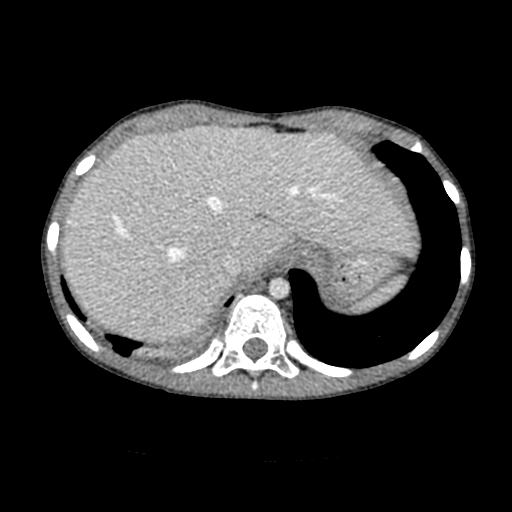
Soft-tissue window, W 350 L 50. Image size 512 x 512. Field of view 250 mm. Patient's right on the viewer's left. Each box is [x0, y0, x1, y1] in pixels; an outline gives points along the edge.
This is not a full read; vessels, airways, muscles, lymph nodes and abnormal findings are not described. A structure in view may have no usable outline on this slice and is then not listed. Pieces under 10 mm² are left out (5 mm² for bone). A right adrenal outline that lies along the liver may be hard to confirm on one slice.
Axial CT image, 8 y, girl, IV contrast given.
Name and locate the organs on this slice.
[{"structure": "spinal canal", "location": ["outline 256,337 260,338 267,344 268,350 262,356 254,360 246,356 243,351 243,345 248,340"]},
{"structure": "right lung", "location": ["[114, 338, 136, 355]"]},
{"structure": "left lung", "location": ["outline 383,142 422,156 453,203 461,243 459,280 439,322 408,351 364,367 334,365 311,353 298,335 294,323 291,271 304,272 313,281 317,299 328,312 344,318 362,318 387,306 406,289 424,251 424,236 410,191 403,179 374,150"], "area": "about 33.8 cm² on this slice"},
{"structure": "esophagus", "location": ["[271, 249, 291, 273]"]},
{"structure": "liver", "location": ["outline 209,124 259,127 284,133 319,131 343,139 366,158 393,188 411,225 416,252 408,255 382,247 359,246 332,253 314,241 299,239 280,247 264,265 238,281 210,317 188,337 177,341 149,341 98,324 74,298 62,264 63,224 73,196 91,171 128,137"], "area": "about 118.7 cm² on this slice"},
{"structure": "spleen", "location": ["outline 398,274 406,274 407,279 402,288 391,299 361,314 353,314 347,310 350,306 367,296 382,283"], "area": "about 2.4 cm² on this slice"},
{"structure": "stomach", "location": ["outline 363,248 395,252 403,255 407,260 394,274 358,299 347,304 330,301 325,297 320,285 323,259 327,256"], "area": "about 8.0 cm² on this slice"},
{"structure": "skeleton", "location": ["[47, 223, 59, 249]", "[67, 315, 97, 350]", "[76, 155, 94, 174]", "outline 214,339 220,342 222,346 216,358 211,363 202,368 189,372 179,372 175,369 176,367 187,363 203,354 210,347", "outline 251,295 263,296 279,311 285,333 283,351 298,370 294,376 283,376 270,368 241,367 221,375 214,374 212,370 223,356 227,346 225,332 230,325 234,308 240,300 with a hole 255,336 266,341 268,351 254,364 244,354 241,347 247,339", "outline 292,340 299,346 303,352 311,358 329,366 344,368 349,372 344,376 329,376 300,361 289,353 286,349 288,343", "[410, 332, 437, 359]", "[444, 181, 459, 202]", "[461, 248, 470, 282]"]},
{"structure": "outer skin contour", "location": ["outline 172,100 204,100 258,112 346,106 392,120 420,136 460,189 473,252 473,269 466,296 451,330 435,353 411,372 377,387 336,397 294,401 221,399 170,393 118,376 82,355 58,321 42,272 41,239 50,205 69,166 95,138 135,110"]}]